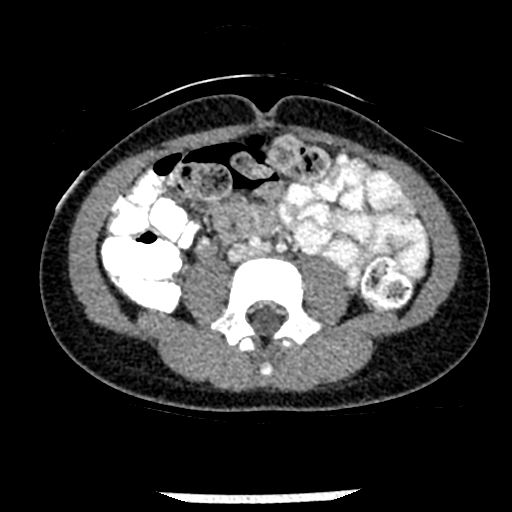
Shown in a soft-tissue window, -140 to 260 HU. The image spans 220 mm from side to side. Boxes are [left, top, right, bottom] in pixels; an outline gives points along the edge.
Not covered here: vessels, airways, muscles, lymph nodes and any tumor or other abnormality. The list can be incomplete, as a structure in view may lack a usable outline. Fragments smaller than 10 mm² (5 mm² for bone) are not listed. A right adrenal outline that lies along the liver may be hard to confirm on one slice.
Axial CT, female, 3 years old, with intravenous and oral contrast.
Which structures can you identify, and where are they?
The small intestine is at outline 180,150 183,153 172,174 173,188 180,198 203,204 234,195 255,201 278,200 291,183 315,184 326,179 338,152 359,156 373,169 391,174 417,209 417,217 430,240 424,278 414,287 391,255 379,254 367,263 359,279 357,293 353,295 347,290 345,274 340,268 282,239 251,236 208,257 196,258 152,225 130,234 104,233 107,216 117,199 156,159. Large intestine at outline 148,227 155,228 167,238 183,257 181,295 170,313 144,307 128,298 109,279 102,265 101,246 107,235 133,235; outline 252,132 263,132 271,137 288,133 323,148 332,160 329,173 316,182 292,181 276,199 255,199 233,193 204,202 178,194 173,178 186,151; [360, 255, 413, 310]. Bones at outline 258,258 289,262 301,277 301,308 320,326 300,344 287,336 274,337 289,314 284,306 273,300 258,300 246,309 244,317 253,330 253,334 248,336 252,349 241,350 240,339 230,345 224,333 211,327 228,307 231,284 238,268 248,260. Skin surface at outline 210,94 234,94 258,104 271,104 293,95 312,95 345,104 405,142 447,182 476,226 489,271 489,302 483,326 472,347 454,367 417,391 372,405 329,411 207,412 162,405 123,393 92,376 66,353 47,321 39,281 44,240 60,199 86,168 141,124 176,104.